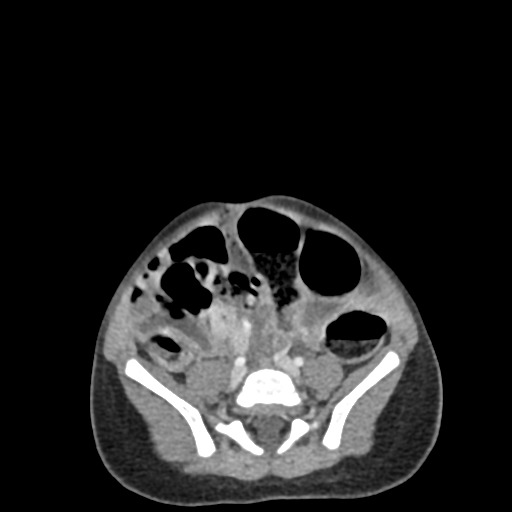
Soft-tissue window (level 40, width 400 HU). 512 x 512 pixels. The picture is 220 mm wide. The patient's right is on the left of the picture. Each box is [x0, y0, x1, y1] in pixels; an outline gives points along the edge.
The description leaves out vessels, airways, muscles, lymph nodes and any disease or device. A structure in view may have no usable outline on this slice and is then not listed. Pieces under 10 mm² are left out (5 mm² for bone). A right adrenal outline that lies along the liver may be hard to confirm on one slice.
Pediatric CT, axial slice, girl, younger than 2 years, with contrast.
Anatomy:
- Large intestine: outline 134,284 141,286 155,304 157,312 153,316 153,320 175,336 191,353 191,361 184,369 170,371 160,366 148,356 133,335 127,308 129,291; outline 254,206 271,208 340,236 349,241 359,254 362,276 357,288 340,297 301,297 293,318 295,332 291,334 273,329 264,283 252,268 236,235 238,214; outline 349,309 370,310 384,317 388,323 388,331 383,345 366,359 356,363 339,361 325,349 323,344 323,331 326,324 337,314
- Small intestine: outline 230,210 237,210 233,232 252,271 261,281 269,324 277,334 291,336 297,332 295,317 304,297 334,300 356,292 364,277 364,258 379,276 393,307 393,316 389,318 363,306 338,311 324,323 320,333 322,350 314,357 291,356 285,346 265,357 198,358 179,337 155,320 158,305 136,280 147,261 166,245
- Skeleton: outline 131,359 134,359 164,387 198,411 203,425 215,448 210,455 202,456 198,453 196,440 190,425 183,415 171,403 130,377 125,372 126,364; outline 236,420 241,423 244,431 251,441 261,448 262,452 260,454 255,454 251,452 244,448 232,437 216,429 216,426 219,423 228,425; [237, 369, 300, 407]; [278, 419, 309, 453]; outline 390,351 397,355 399,360 398,364 369,387 354,402 344,420 338,446 333,449 327,447 323,443 323,439 330,425 334,408 380,363
- Outer skin contour: outline 274,196 304,200 334,216 372,248 409,291 433,345 441,374 443,407 433,447 419,469 402,483 374,495 353,499 279,499 194,507 172,505 139,495 110,474 98,454 92,433 92,358 106,307 124,275 150,241 187,208 212,200 252,202